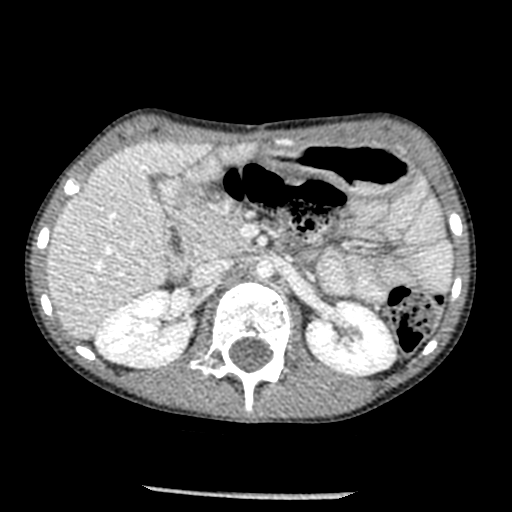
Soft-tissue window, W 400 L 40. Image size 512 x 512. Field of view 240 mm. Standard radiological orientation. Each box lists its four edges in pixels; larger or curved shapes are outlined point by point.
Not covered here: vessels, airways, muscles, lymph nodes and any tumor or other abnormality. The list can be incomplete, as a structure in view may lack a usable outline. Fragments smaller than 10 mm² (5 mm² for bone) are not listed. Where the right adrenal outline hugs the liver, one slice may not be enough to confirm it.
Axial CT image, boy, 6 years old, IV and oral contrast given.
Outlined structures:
| Label | Position |
|---|---|
| Vertebral canal | left=228, top=336, right=273, bottom=372 |
| Liver | outline (140, 141) (207, 143) (211, 148) (179, 173) (152, 172) (147, 175) (147, 183) (163, 211) (161, 243) (170, 273) (167, 278) (156, 287) (140, 291) (121, 302) (98, 322) (88, 338) (77, 339) (60, 322) (48, 290) (46, 258) (54, 227) (67, 202) (81, 190) (91, 172) (120, 148) |
| Stomach | outline (316, 141) (388, 144) (410, 160) (413, 169) (411, 177) (390, 196) (358, 195) (329, 179) (273, 163) (261, 155) (264, 151) (290, 150) (300, 144) |
| Pancreas | outline (191, 204) (205, 205) (222, 215) (246, 240) (256, 246) (255, 253) (222, 256) (194, 263) (192, 261) (192, 243) (181, 220) (184, 210) |
| Duodenum | outline (185, 180) (195, 181) (200, 186) (200, 191) (183, 207) (179, 216) (180, 223) (190, 247) (189, 269) (185, 274) (180, 275) (171, 269) (168, 262) (164, 241) (164, 227) (169, 206) (178, 188) |
| Small bowel | outline (240, 142) (257, 142) (260, 147) (254, 157) (224, 165) (220, 176) (211, 181) (201, 182) (192, 177) (184, 177) (178, 183) (167, 203) (164, 203) (154, 190) (150, 182) (150, 176) (177, 176) (200, 161) (214, 148) (224, 144); outline (420, 171) (429, 181) (444, 215) (453, 253) (449, 287) (429, 289) (397, 281) (387, 288) (383, 300) (376, 304) (351, 296) (327, 295) (320, 286) (315, 261) (304, 261) (298, 255) (322, 245) (337, 249) (362, 247) (366, 242) (350, 239) (348, 232) (353, 200) (356, 197) (391, 199) (407, 188) |
| Large bowel | outline (250, 161) (260, 162) (290, 180) (309, 176) (345, 190) (349, 201) (339, 228) (318, 243) (291, 248) (268, 224) (244, 217) (231, 199) (212, 197) (208, 193) (207, 184) (218, 182) (226, 173) (227, 166); outline (397, 284) (403, 284) (431, 294) (442, 293) (445, 296) (443, 313) (438, 326) (431, 336) (407, 358) (402, 357) (396, 336) (384, 310) (386, 293) (390, 287) |
| Right kidney | outline (162, 289) (169, 294) (170, 303) (159, 321) (160, 324) (190, 317) (195, 319) (181, 356) (161, 367) (139, 368) (115, 363) (101, 355) (94, 345) (97, 328) (134, 298) |
| Left kidney | outline (343, 300) (369, 309) (386, 326) (396, 347) (396, 357) (390, 366) (367, 375) (351, 375) (328, 367) (312, 354) (306, 342) (305, 331) (313, 320) (326, 320) (339, 337) (350, 337) (352, 331) (335, 314) (337, 303) |
| Bone | left=37, top=227, right=49, bottom=248; left=41, top=294, right=52, bottom=315; left=64, top=179, right=79, bottom=194; left=76, top=346, right=94, bottom=360; outline (249, 282) (260, 284) (282, 296) (290, 319) (290, 333) (283, 352) (283, 367) (277, 380) (258, 380) (253, 387) (251, 409) (247, 410) (244, 385) (239, 376) (232, 372) (221, 377) (211, 372) (205, 374) (197, 367) (192, 368) (190, 363) (203, 358) (210, 349) (220, 300) (234, 288) with a hole (242, 336) (257, 336) (268, 343) (274, 353) (255, 372) (244, 372) (229, 358) (229, 347); left=423, top=340, right=436, bottom=354; left=449, top=213, right=462, bottom=235; left=452, top=278, right=461, bottom=298 |
| Body surface (skin) | outline (144, 108) (248, 124) (386, 112) (421, 127) (438, 145) (459, 183) (469, 209) (475, 241) (475, 286) (471, 308) (458, 340) (446, 357) (415, 385) (378, 407) (342, 421) (315, 424) (232, 423) (167, 413) (106, 391) (72, 369) (47, 342) (30, 309) (24, 274) (28, 234) (42, 201) (68, 164) (113, 121) |